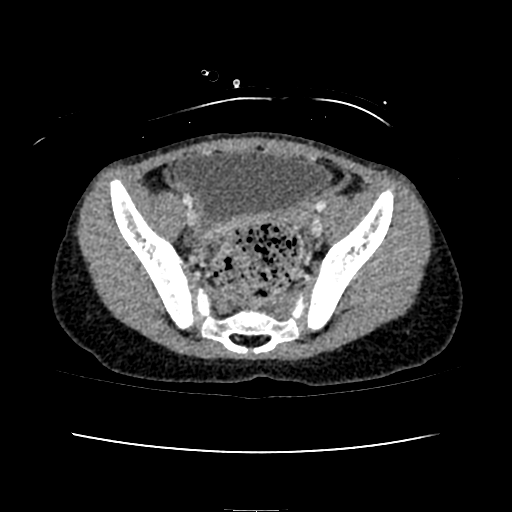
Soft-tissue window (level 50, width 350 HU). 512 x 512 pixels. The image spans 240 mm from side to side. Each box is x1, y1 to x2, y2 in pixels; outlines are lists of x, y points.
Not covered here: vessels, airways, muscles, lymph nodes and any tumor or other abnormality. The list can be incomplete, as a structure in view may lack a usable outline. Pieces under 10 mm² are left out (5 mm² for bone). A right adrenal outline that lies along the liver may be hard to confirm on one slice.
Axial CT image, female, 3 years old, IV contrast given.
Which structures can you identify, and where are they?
Urinary bladder: outline [242, 150, 259, 150, 317, 163, 329, 170, 330, 177, 325, 185, 292, 211, 208, 223, 192, 195, 175, 182, 174, 166, 188, 155]. Rectum at outline [258, 220, 274, 220, 292, 227, 301, 238, 303, 252, 297, 273, 277, 296, 262, 305, 246, 307, 220, 292, 212, 279, 210, 263, 216, 248, 229, 234]. Uterus and cervix: x1=214 y1=218 x2=250 y2=233. Large intestine: x1=280 y1=202 x2=312 y2=229. Bones: outline [114, 180, 118, 180, 124, 187, 149, 228, 171, 245, 180, 260, 179, 265, 191, 297, 193, 316, 192, 322, 187, 327, 180, 327, 172, 318, 143, 264, 119, 230, 110, 194, 110, 183]; outline [200, 290, 207, 298, 208, 315, 213, 319, 223, 321, 241, 312, 263, 314, 279, 323, 292, 319, 298, 329, 297, 336, 288, 341, 277, 343, 270, 350, 256, 353, 254, 351, 255, 348, 263, 346, 270, 341, 272, 338, 270, 334, 232, 332, 228, 335, 230, 341, 247, 350, 244, 353, 229, 350, 221, 342, 202, 334, 202, 326, 207, 316, 203, 315, 198, 309, 197, 298]; x1=293 y1=298 x2=303 y2=317; outline [388, 190, 393, 196, 392, 215, 381, 243, 348, 282, 325, 323, 316, 329, 309, 327, 308, 312, 312, 293, 324, 258, 334, 244, 347, 236, 361, 222, 379, 196]. The skin surface is at outline [246, 131, 278, 132, 316, 140, 389, 166, 411, 181, 443, 233, 462, 289, 457, 326, 447, 345, 435, 357, 418, 367, 387, 377, 336, 386, 314, 387, 271, 379, 225, 384, 164, 383, 127, 377, 108, 369, 64, 331, 51, 301, 52, 270, 70, 215, 91, 180, 106, 166, 127, 156, 195, 136].